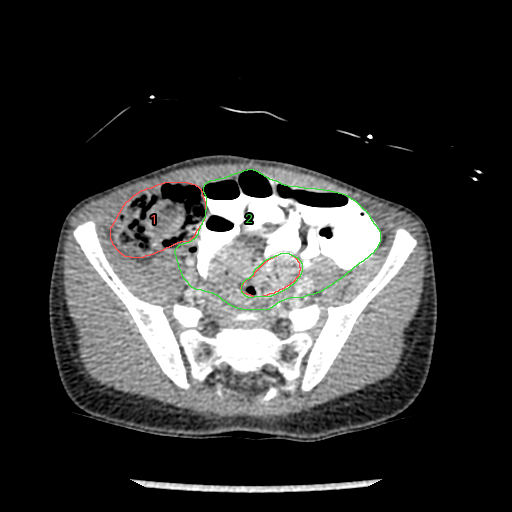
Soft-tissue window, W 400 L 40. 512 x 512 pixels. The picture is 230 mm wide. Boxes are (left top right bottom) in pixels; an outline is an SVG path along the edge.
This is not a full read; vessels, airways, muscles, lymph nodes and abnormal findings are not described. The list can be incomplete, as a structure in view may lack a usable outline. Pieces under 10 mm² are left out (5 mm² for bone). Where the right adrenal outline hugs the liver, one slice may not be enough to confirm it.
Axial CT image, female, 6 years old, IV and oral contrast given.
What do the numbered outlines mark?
1: large intestine
2: small intestine
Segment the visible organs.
Small intestine: outline M247 169L256 170L285 185L330 190L349 196L366 210L379 229L377 248L323 290L287 298L269 309L237 308L211 292L191 287L181 274L174 251L179 244L190 241L198 233L206 209L203 186L210 180Z with a hole M281 253H288L301 262L302 270L297 279L270 296H246L241 291L242 283L265 260Z; 36.4 cm²
Large intestine: outline M164 182H188L198 186L205 201L204 220L189 241L178 242L143 257L124 256L112 244L110 227L122 206L133 195Z; (240 253 300 296); 14.3 cm²
Bones: outline M87 222H93L107 262L128 291L139 300L162 308L178 345L187 388L179 386L162 370L136 323L131 321L133 318L125 304L84 253L73 233L78 226Z; (173 304 201 327); outline M314 304L323 309L319 311L314 325L301 332L306 333L312 343L300 359L299 374L292 380L287 379L277 365L268 362L256 370L245 372L221 361L218 364L212 363L211 370L203 379L193 376L190 361L180 340L182 332L196 330L202 337L214 339L223 329L262 328L282 341L296 333L289 315L297 308Z; (236 314 256 319); (267 390 273 397); outline M399 229L405 230L416 241L415 245L402 266L360 312L347 339L323 377L310 389L304 390L302 384L308 360L328 318L327 309L348 304L367 287L387 259Z
Skin surface: outline M213 155L305 168L397 203L422 222L433 257L436 331L425 381L415 399L399 415L375 427L313 441L277 439L253 433L183 438L100 421L86 414L70 398L56 366L49 324L52 267L66 218L79 203L94 194L179 162Z